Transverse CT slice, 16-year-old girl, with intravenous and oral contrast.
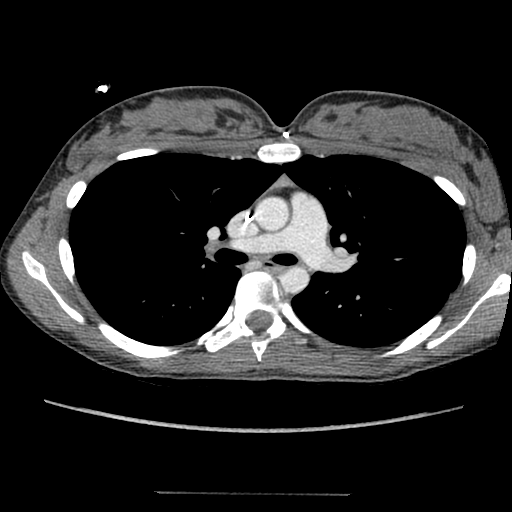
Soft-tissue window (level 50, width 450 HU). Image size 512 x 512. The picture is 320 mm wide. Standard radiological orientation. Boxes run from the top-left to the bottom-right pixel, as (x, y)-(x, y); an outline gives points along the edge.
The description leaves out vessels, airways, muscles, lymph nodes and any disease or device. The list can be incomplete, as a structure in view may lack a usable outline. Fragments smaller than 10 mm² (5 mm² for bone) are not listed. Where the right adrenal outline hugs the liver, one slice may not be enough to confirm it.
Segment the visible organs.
| Structure | Location |
|---|---|
| Right breast | outline (192, 86) (226, 88) (251, 98) (269, 120) (266, 133) (244, 141) (120, 141) (95, 152) (76, 171) (64, 168) (62, 153) (68, 142) (103, 112) (143, 94) |
| Right lung | outline (159, 154) (197, 154) (231, 161) (256, 160) (271, 166) (271, 182) (224, 225) (211, 225) (205, 232) (206, 241) (202, 245) (205, 260) (218, 264) (216, 253) (224, 248) (240, 252) (246, 258) (233, 264) (239, 276) (227, 308) (200, 335) (168, 345) (135, 339) (100, 314) (78, 280) (70, 244) (72, 213) (91, 182) (119, 162) |
| Spinal canal | (246, 310)-(270, 330) |
| Esophagus | (261, 260)-(283, 271) |
| Left lung | outline (304, 156) (321, 160) (331, 156) (366, 156) (393, 162) (428, 178) (455, 203) (465, 229) (459, 280) (447, 293) (443, 304) (410, 333) (382, 345) (349, 345) (317, 333) (294, 310) (292, 300) (309, 286) (317, 272) (342, 274) (348, 271) (358, 262) (360, 248) (367, 241) (358, 238) (357, 248) (349, 251) (343, 245) (348, 240) (348, 234) (343, 231) (337, 237) (340, 244) (332, 243) (330, 231) (333, 226) (324, 204) (287, 173) (287, 165) |
| Left breast | outline (338, 91) (407, 96) (434, 106) (468, 126) (490, 150) (503, 179) (507, 210) (502, 220) (482, 222) (461, 178) (436, 157) (389, 147) (310, 137) (296, 130) (296, 119) (310, 102) |
| Bones | outline (24, 252) (27, 252) (44, 267) (48, 283) (63, 301) (82, 317) (83, 320) (81, 322) (71, 317) (63, 309) (51, 291) (41, 281) (32, 277) (28, 273) (22, 258) (22, 254); (58, 239)-(73, 280); (66, 181)-(85, 207); outline (101, 324) (105, 324) (124, 336) (137, 342) (151, 346) (167, 348) (171, 352) (176, 352) (167, 356) (157, 358) (144, 358) (134, 355) (110, 341) (99, 328); outline (142, 148) (152, 149) (156, 151) (148, 155) (141, 155) (126, 159) (118, 159) (118, 156) (124, 152); outline (254, 271) (268, 274) (277, 286) (277, 299) (270, 295) (271, 292) (268, 288) (260, 300) (273, 308) (277, 308) (278, 303) (289, 306) (308, 331) (304, 332) (298, 329) (279, 307) (276, 311) (285, 328) (281, 334) (266, 343) (261, 358) (258, 360) (251, 344) (253, 341) (262, 341) (270, 337) (267, 329) (273, 323) (273, 314) (264, 309) (254, 309) (244, 320) (252, 332) (250, 335) (241, 335) (217, 350) (209, 351) (204, 342) (198, 343) (199, 339) (212, 330) (211, 334) (214, 336) (225, 327) (224, 325) (217, 327) (217, 325) (228, 309) (235, 305) (239, 281) (247, 273); (258, 143)-(299, 162); outline (437, 316) (440, 317) (439, 324) (425, 339) (403, 352) (395, 354) (385, 354) (398, 347) (410, 335); outline (503, 273) (509, 276) (509, 288) (505, 293) (496, 294) (486, 298) (477, 306) (465, 323) (453, 333) (437, 345) (430, 348) (427, 346) (429, 342) (441, 337) (447, 331) (454, 328) (468, 314) (472, 307) (491, 287) (498, 276); outline (436, 176) (445, 178) (451, 182) (460, 191) (465, 202) (461, 204) (455, 201) (435, 181) (434, 178); (463, 245)-(476, 282) |
| Skin surface | outline (176, 86) (231, 88) (252, 99) (280, 124) (290, 121) (306, 105) (324, 94) (340, 90) (374, 90) (423, 100) (469, 126) (496, 159) (506, 186) (506, 205) (510, 214) (510, 299) (493, 344) (467, 359) (376, 385) (286, 380) (208, 381) (138, 377) (112, 371) (38, 327) (1, 288) (1, 240) (57, 154) (82, 126) (117, 102) (144, 92) |